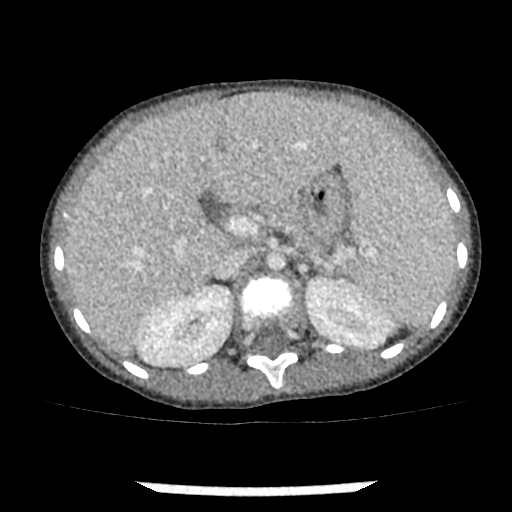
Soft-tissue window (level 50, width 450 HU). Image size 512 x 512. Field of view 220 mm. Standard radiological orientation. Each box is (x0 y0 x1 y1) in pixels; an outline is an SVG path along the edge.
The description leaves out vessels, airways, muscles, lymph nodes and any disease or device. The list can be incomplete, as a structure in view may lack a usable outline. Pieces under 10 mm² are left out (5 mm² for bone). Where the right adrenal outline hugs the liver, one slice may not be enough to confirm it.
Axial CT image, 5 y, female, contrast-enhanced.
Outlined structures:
The liver is at outline M253 93L318 98L350 106L361 114L348 125L336 162L311 179L289 203L257 204L229 199L211 187L200 189L194 199L203 221L224 232L230 246L205 280L159 299L143 312L132 331V355L112 349L86 319L66 276V241L82 183L102 156L136 126L201 104Z. The right kidney is at outline M207 284L224 285L232 296V325L219 349L208 358L187 366H157L143 360L135 349L134 338L136 327L145 314L163 300Z. The gallbladder is at (197 189 227 223). Spinal canal: (257 325 286 355). Pancreas at (260 205 299 223). Stomach: outline M332 170H337L345 182L350 202V219L342 237L332 245L323 246L309 240L299 229L298 226L302 217L298 210V197L310 183Z. Left kidney: outline M317 276L345 279L364 289L392 316L398 326L397 331L387 335L385 342L375 349H357L341 345L319 334L312 325L306 308L307 284Z. Spleen: outline M362 117H371L414 153L435 182L449 214L453 238L451 278L429 319L419 326L394 316L350 274L358 262H375L381 255L373 242L358 243L354 238V202L340 158L348 130Z. The bones are at (54 248 63 268); (74 310 88 330); (125 362 146 377); (189 363 206 373); (242 277 291 317); outline M286 352L293 353L296 356V359L294 362L289 364L284 369L281 377V384L278 387L274 386L261 370L251 366L248 362V359L251 356H265L270 359H275Z; (327 344 341 353); (382 344 401 357); (431 304 445 326); (447 190 459 210); (457 244 467 266). The skin surface is at outline M266 79L315 80L353 86L392 102L412 117L443 151L473 202L481 250L477 284L465 313L448 338L420 363L375 387L249 409L187 410L164 405L101 374L79 354L63 332L42 280L40 244L46 210L60 179L81 148L123 110L148 98L189 86Z.